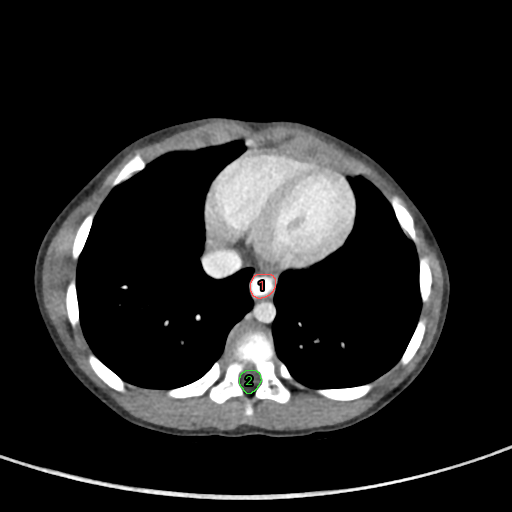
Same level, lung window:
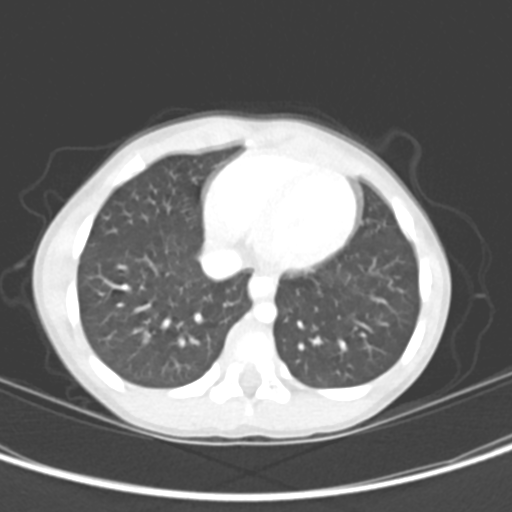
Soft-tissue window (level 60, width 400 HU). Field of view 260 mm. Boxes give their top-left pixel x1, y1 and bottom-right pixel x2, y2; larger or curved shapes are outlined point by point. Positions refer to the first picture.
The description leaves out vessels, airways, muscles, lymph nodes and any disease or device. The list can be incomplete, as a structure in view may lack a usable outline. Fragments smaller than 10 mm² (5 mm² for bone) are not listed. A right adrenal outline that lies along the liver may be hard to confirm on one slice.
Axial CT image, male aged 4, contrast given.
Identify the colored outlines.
1: esophagus
2: vertebral canal
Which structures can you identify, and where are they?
- Right lung: outline [235, 144, 240, 144, 243, 150, 209, 180, 203, 193, 203, 243, 197, 259, 203, 272, 213, 280, 224, 280, 248, 270, 249, 309, 229, 329, 219, 356, 197, 379, 177, 387, 144, 387, 131, 383, 94, 352, 80, 321, 76, 274, 94, 219, 115, 188, 159, 158, 177, 153, 197, 154]
- Heart: outline [247, 153, 272, 153, 304, 159, 341, 173, 355, 204, 353, 224, 342, 243, 306, 265, 288, 267, 268, 262, 242, 241, 226, 245, 210, 241, 205, 219, 210, 189, 234, 160]
- Vertebral canal: x1=239 y1=370 x2=261 y2=393
- Esophagus: x1=250 y1=274 x2=275 y2=298
- Left lung: outline [360, 180, 372, 186, 388, 204, 400, 230, 413, 246, 417, 259, 419, 314, 403, 352, 386, 371, 359, 385, 311, 387, 299, 381, 278, 355, 272, 331, 278, 315, 274, 297, 283, 274, 310, 272, 347, 242, 360, 216]
- Bone: x1=66 y1=284 x2=78 y2=324; outline [89, 216, 91, 216, 91, 224, 87, 237, 81, 250, 75, 257, 73, 254, 73, 243, 75, 236, 83, 222]; outline [91, 357, 98, 360, 120, 379, 123, 384, 122, 390, 117, 390, 108, 385, 94, 371, 90, 363]; x1=114 y1=156 x2=143 y2=183; outline [216, 363, 219, 366, 219, 375, 203, 393, 200, 395, 184, 398, 178, 398, 170, 395, 169, 393, 172, 390, 181, 388, 200, 379]; outline [235, 363, 241, 365, 241, 370, 238, 373, 237, 382, 242, 393, 241, 395, 231, 396, 223, 402, 218, 403, 210, 397, 210, 392, 212, 388, 216, 387, 225, 379, 227, 369, 232, 364]; outline [254, 334, 263, 336, 270, 345, 272, 353, 269, 360, 273, 364, 274, 375, 289, 393, 288, 399, 283, 403, 256, 396, 256, 392, 262, 383, 261, 374, 254, 362, 247, 359, 245, 360, 238, 354, 238, 348, 249, 336]; x1=280 y1=365 x2=289 y2=377; x1=320 y1=386 x2=369 y2=400; outline [395, 199, 410, 215, 415, 232, 415, 238, 413, 238, 401, 225, 393, 205, 393, 200]; outline [420, 322, 422, 322, 424, 326, 424, 332, 420, 344, 412, 357, 406, 363, 404, 363, 402, 358]; x1=420 y1=259 x2=431 y2=300
- Body surface (skin): outline [220, 117, 295, 121, 345, 140, 376, 161, 396, 181, 421, 212, 439, 245, 447, 268, 449, 294, 445, 319, 435, 347, 414, 379, 386, 405, 361, 421, 333, 431, 294, 437, 189, 437, 151, 430, 123, 418, 88, 390, 67, 366, 48, 334, 36, 300, 34, 270, 42, 240, 59, 213, 111, 158, 132, 142, 175, 124]